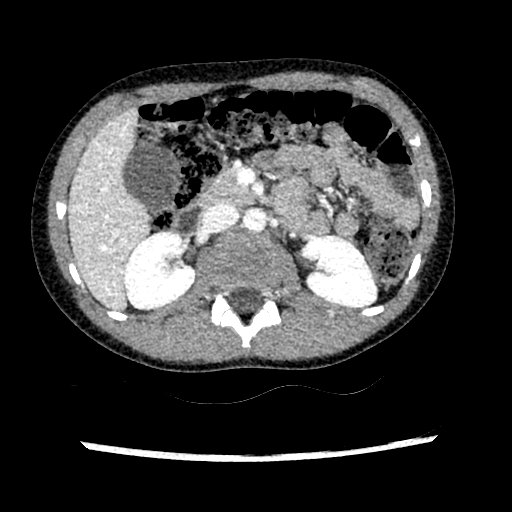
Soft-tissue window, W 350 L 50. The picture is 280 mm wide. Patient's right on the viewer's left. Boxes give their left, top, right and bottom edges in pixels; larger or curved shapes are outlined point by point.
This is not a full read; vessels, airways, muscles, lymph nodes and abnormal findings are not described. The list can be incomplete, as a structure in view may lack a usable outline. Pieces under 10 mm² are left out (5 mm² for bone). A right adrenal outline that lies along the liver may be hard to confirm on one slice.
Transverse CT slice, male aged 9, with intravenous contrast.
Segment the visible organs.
Liver: outline (134, 106) (137, 109) (132, 144) (119, 168) (119, 180) (144, 210) (149, 223) (146, 233) (131, 248) (123, 265) (121, 281) (126, 307) (115, 311) (96, 300) (78, 267) (69, 234) (68, 199) (76, 166) (92, 137) (109, 120)
Gallbladder: outline (143, 144) (152, 144) (164, 148) (175, 161) (177, 171) (175, 196) (172, 203) (161, 211) (152, 210) (141, 204) (122, 182) (121, 171) (124, 162) (135, 147)
Right kidney: outline (164, 231) (181, 236) (182, 248) (179, 254) (182, 261) (193, 268) (194, 278) (189, 287) (175, 299) (153, 309) (139, 309) (132, 305) (127, 297) (124, 270) (132, 251) (143, 239)
Large intestine: outline (249, 89) (336, 89) (347, 92) (352, 103) (341, 119) (326, 123) (317, 138) (310, 142) (280, 140) (256, 148) (236, 149) (227, 147) (198, 123) (195, 126) (198, 139) (222, 153) (227, 167) (215, 175) (198, 198) (176, 215) (170, 230) (152, 232) (150, 214) (165, 212) (173, 205) (178, 192) (179, 169) (176, 157) (165, 146) (136, 142) (140, 105) (189, 96) (216, 97); outline (376, 220) (387, 220) (401, 227) (414, 229) (417, 232) (415, 251) (407, 272) (403, 280) (391, 288) (383, 287) (377, 282) (359, 243) (362, 232)
Duodenum: left=174, top=201, right=204, bottom=237
Pancreas: left=204, top=170, right=254, bottom=205
Spinal canal: left=228, top=285, right=262, bottom=312
Small intestine: outline (358, 102) (368, 102) (381, 108) (405, 141) (416, 175) (420, 224) (410, 227) (377, 217) (358, 189) (346, 186) (337, 177) (315, 191) (315, 201) (330, 220) (340, 211) (351, 212) (360, 222) (358, 232) (350, 238) (332, 229) (303, 239) (279, 222) (268, 203) (268, 191) (276, 177) (258, 167) (250, 158) (262, 150) (276, 149) (284, 142) (326, 147) (320, 138) (322, 129) (329, 123) (342, 121)
Left kidney: outline (325, 235) (344, 238) (361, 254) (377, 287) (377, 297) (374, 302) (363, 307) (340, 305) (320, 297) (307, 285) (306, 278) (316, 268) (317, 262) (303, 257) (301, 250) (311, 239)
Skeleton: left=56, top=202, right=66, bottom=218; left=69, top=264, right=80, bottom=283; left=108, top=311, right=126, bottom=320; outline (218, 295) (222, 297) (244, 327) (251, 324) (253, 318) (263, 308) (267, 301) (272, 301) (274, 303) (280, 321) (279, 323) (260, 328) (250, 338) (248, 342) (249, 346) (245, 347) (242, 345) (241, 336) (231, 326) (222, 326) (219, 324) (217, 325) (212, 321) (212, 307); left=362, top=306, right=383, bottom=315; left=408, top=254, right=420, bottom=279; left=410, top=136, right=419, bottom=146; left=420, top=180, right=431, bottom=205
Outer skin contour: outline (268, 58) (328, 59) (370, 68) (397, 85) (427, 118) (445, 152) (454, 196) (451, 249) (437, 287) (421, 309) (388, 338) (349, 359) (320, 368) (180, 372) (149, 367) (114, 353) (86, 335) (61, 311) (44, 286) (36, 266) (31, 235) (32, 202) (48, 152) (67, 123) (88, 100) (130, 74) (175, 64)